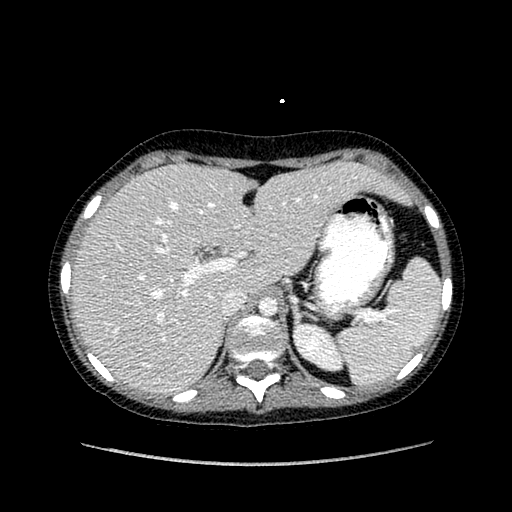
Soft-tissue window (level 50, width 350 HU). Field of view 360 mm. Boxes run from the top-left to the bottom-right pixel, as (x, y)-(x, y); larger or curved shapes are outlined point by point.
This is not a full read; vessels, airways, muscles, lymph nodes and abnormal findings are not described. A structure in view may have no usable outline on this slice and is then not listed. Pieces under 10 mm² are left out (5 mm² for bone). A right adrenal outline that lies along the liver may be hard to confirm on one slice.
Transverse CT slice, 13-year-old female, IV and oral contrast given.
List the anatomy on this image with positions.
Spinal canal: (247, 360)-(267, 378)
Liver: outline (337, 161) (357, 162) (382, 172) (404, 190) (412, 204) (366, 191) (353, 191) (342, 197) (326, 216) (305, 265) (298, 271) (282, 275) (275, 282) (256, 285) (248, 292) (241, 305) (225, 320) (209, 367) (199, 379) (187, 386) (154, 391) (132, 385) (114, 375) (95, 355) (76, 319) (73, 275) (78, 252) (90, 224) (122, 186) (147, 170) (170, 164) (197, 164) (231, 170) (262, 185) (278, 174) with a hole (203, 247) (211, 247) (215, 251) (214, 257) (207, 262) (198, 255); 204.9 cm²
Gallbladder: (199, 248)-(214, 261)
Spleen: outline (416, 257) (429, 264) (440, 283) (435, 324) (395, 373) (377, 383) (356, 385) (350, 378) (336, 337) (345, 329) (382, 321) (388, 314) (387, 298) (391, 286) (403, 276) (408, 263); 34.4 cm²
Stomach: outline (355, 195) (371, 198) (385, 210) (393, 233) (394, 258) (378, 291) (368, 302) (351, 309) (339, 319) (329, 320) (318, 313) (313, 295) (314, 277) (320, 261) (318, 247) (332, 212); 37.0 cm²
Left adrenal gland: outline (293, 305) (296, 305) (299, 310) (314, 315) (319, 320) (315, 321) (302, 316) (299, 322) (296, 324) (293, 321); 1.2 cm²
Left kidney: (293, 323)-(342, 370); 7.9 cm²
Bones: (61, 263)-(70, 292); outline (96, 196) (100, 196) (99, 204) (96, 210) (89, 217) (85, 217) (85, 209); outline (90, 353) (110, 373) (112, 377) (111, 380) (107, 380) (93, 366) (88, 357) (88, 354); (174, 389)-(196, 402); outline (272, 374) (278, 374) (280, 377) (277, 381) (270, 384) (265, 389) (261, 401) (257, 400) (253, 392) (249, 388) (238, 383) (236, 380) (238, 377) (241, 376) (247, 377) (257, 382); (241, 315)-(267, 325); (241, 352)-(272, 361); (321, 387)-(344, 398); outline (420, 353) (422, 357) (416, 366) (399, 379) (397, 376) (400, 370) (414, 356); (424, 206)-(438, 227); (441, 278)-(451, 309)
Skin surface: outline (188, 128) (251, 136) (315, 130) (362, 132) (394, 148) (422, 177) (453, 223) (463, 260) (464, 287) (461, 314) (449, 346) (433, 371) (412, 393) (389, 407) (339, 419) (261, 427) (191, 425) (159, 421) (127, 411) (94, 390) (78, 374) (56, 332) (48, 298) (50, 259) (60, 228) (81, 194) (129, 150) (163, 132)